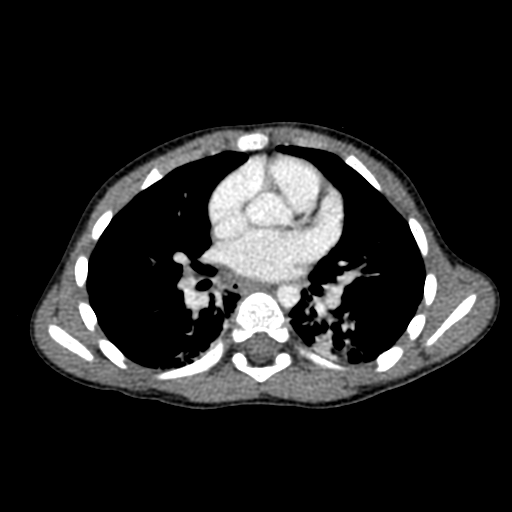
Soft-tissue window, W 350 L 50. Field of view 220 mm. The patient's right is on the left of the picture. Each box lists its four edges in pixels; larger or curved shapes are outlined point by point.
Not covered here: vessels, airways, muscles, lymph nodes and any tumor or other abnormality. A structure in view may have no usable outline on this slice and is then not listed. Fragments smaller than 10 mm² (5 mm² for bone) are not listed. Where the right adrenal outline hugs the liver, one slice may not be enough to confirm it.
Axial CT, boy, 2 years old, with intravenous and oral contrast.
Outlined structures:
[{"structure": "right lung", "location": ["outline (227, 151) (239, 152) (245, 159) (211, 191) (206, 205) (210, 242) (194, 259) (215, 270) (209, 278) (211, 284) (205, 289) (198, 287) (204, 276) (194, 269) (193, 261) (184, 252) (175, 251) (171, 256) (182, 267) (176, 288) (183, 296) (191, 319) (196, 320) (200, 312) (212, 304) (216, 312) (219, 310) (224, 315) (221, 328) (204, 349) (193, 355) (180, 352) (176, 356) (179, 359) (177, 365) (142, 365) (125, 355) (98, 322) (87, 288) (90, 257) (112, 219) (139, 193) (180, 166)", "left=224, top=296, right=235, bottom=313"], "area": "area 35.5 cm²"},
{"structure": "heart", "location": ["outline (269, 154) (293, 156) (310, 163) (336, 190) (341, 200) (339, 235) (312, 268) (297, 279) (276, 281) (246, 277) (223, 266) (214, 251) (209, 215) (213, 193) (223, 180) (247, 161)"], "area": "area 24.8 cm²"},
{"structure": "esophagus", "location": ["left=223, top=273, right=267, bottom=292"]},
{"structure": "vertebral canal", "location": ["outline (259, 333) (266, 334) (274, 341) (275, 351) (273, 356) (268, 361) (263, 363) (254, 363) (246, 355) (245, 343) (252, 336)"]},
{"structure": "left lung", "location": ["outline (288, 147) (321, 150) (336, 156) (383, 197) (405, 221) (415, 241) (424, 272) (421, 298) (399, 336) (386, 349) (381, 346) (372, 357) (366, 357) (354, 341) (356, 338) (352, 333) (356, 329) (356, 320) (350, 316) (350, 310) (344, 308) (343, 296) (357, 278) (380, 274) (363, 271) (368, 264) (364, 255) (358, 265) (343, 269) (332, 279) (321, 283) (320, 293) (311, 290) (311, 274) (342, 237) (345, 200) (343, 193) (315, 164) (283, 150)", "left=293, top=320, right=324, bottom=341", "left=334, top=337, right=342, bottom=347"], "area": "area 23.0 cm²"},
{"structure": "bone", "location": ["outline (52, 325) (63, 330) (81, 344) (90, 353) (92, 358) (90, 360) (86, 359) (55, 340) (49, 331) (49, 328)", "left=75, top=257, right=87, bottom=285", "left=79, top=303, right=96, bottom=330", "left=92, top=211, right=111, bottom=238", "left=100, top=340, right=125, bottom=367", "left=142, top=169, right=161, bottom=188", "outline (220, 343) (222, 346) (222, 350) (219, 358) (206, 369) (189, 375) (178, 377) (160, 377) (162, 374) (166, 372) (176, 370) (192, 364) (202, 358)", "outline (237, 353) (243, 355) (246, 361) (246, 365) (251, 368) (263, 368) (274, 366) (276, 364) (277, 356) (283, 353) (289, 356) (289, 363) (285, 367) (274, 372) (264, 380) (258, 381) (236, 366) (232, 359) (234, 355)", "outline (255, 293) (266, 294) (276, 303) (283, 317) (283, 321) (279, 327) (285, 328) (287, 331) (287, 337) (285, 340) (278, 341) (264, 330) (255, 331) (249, 337) (241, 341) (236, 341) (234, 339) (234, 331) (244, 329) (236, 320) (239, 307) (246, 298)", "left=238, top=134, right=266, bottom=149", "left=310, top=354, right=338, bottom=367", "outline (350, 156) (353, 156) (358, 160) (373, 176) (379, 185) (378, 189) (368, 181) (361, 173) (347, 163) (346, 160)", "left=377, top=347, right=402, bottom=371", "left=408, top=315, right=424, bottom=339", "left=409, top=219, right=427, bottom=254", "left=424, top=274, right=436, bottom=304", "outline (471, 295) (474, 295) (475, 299) (469, 310) (448, 327) (432, 343) (428, 344) (428, 340) (453, 311)"]},
{"structure": "body surface (skin)", "location": ["outline (266, 122) (298, 122) (330, 128) (367, 143) (395, 163) (415, 187) (447, 244) (493, 283) (498, 308) (483, 337) (454, 360) (409, 383) (355, 403) (328, 408) (273, 405) (209, 409) (181, 407) (89, 387) (49, 366) (32, 342) (32, 313) (82, 213) (98, 189) (141, 154) (178, 136) (212, 127)"]}]